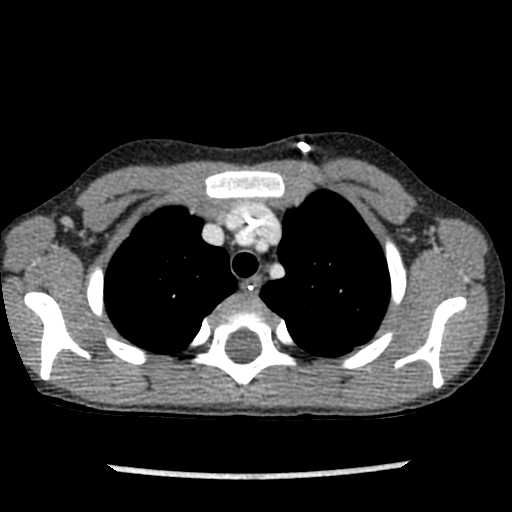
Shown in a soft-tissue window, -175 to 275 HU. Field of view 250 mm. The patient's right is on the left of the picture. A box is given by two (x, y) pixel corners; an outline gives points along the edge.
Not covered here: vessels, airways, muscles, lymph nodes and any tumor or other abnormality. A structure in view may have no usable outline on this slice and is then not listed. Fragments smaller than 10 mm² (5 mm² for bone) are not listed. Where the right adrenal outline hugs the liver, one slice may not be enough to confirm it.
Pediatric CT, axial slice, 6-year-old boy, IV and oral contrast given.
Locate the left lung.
Outline (317, 192) (336, 194) (357, 213) (381, 250) (389, 277) (387, 304) (373, 334) (340, 355) (317, 355) (301, 347) (290, 334) (285, 319) (260, 296) (269, 282) (280, 280) (286, 274) (278, 256) (284, 217).
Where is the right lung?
Outline (165, 208) (182, 208) (201, 221) (200, 238) (206, 244) (225, 251) (229, 271) (235, 280) (235, 288) (202, 317) (193, 338) (182, 349) (169, 353) (141, 347) (125, 337) (110, 318) (104, 300) (106, 273) (112, 259) (143, 220).
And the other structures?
Vertebral canal: (226, 329)-(261, 362)
Esophagus: (240, 276)-(260, 293)
Bone: outline (29, 292) (41, 292) (54, 300) (60, 309) (68, 335) (89, 355) (89, 357) (86, 358) (69, 348) (61, 349) (56, 353) (52, 361) (49, 378) (47, 379) (43, 379) (40, 374) (42, 361) (40, 359) (41, 339) (44, 325) (41, 318) (28, 307) (24, 301) (24, 297); (87, 270)-(103, 314); outline (108, 339) (113, 339) (138, 349) (141, 352) (143, 361) (139, 364) (133, 364) (123, 360) (110, 349) (107, 344); (194, 319)-(210, 344); outline (240, 314) (253, 314) (260, 322) (268, 326) (271, 341) (276, 350) (288, 356) (294, 363) (268, 365) (248, 382) (242, 383) (236, 381) (225, 370) (217, 366) (197, 362) (195, 360) (198, 355) (205, 354) (210, 350) (216, 328) (222, 324) (231, 324) (231, 319) with a hole (242, 325) (247, 326) (258, 334) (262, 347) (261, 354) (248, 364) (236, 364) (224, 352) (227, 335); (206, 171)-(284, 197); (276, 320)-(290, 342); outline (385, 334) (391, 335) (390, 340) (383, 350) (371, 361) (356, 368) (349, 368) (345, 365) (349, 359); (386, 245)-(405, 301); outline (455, 297) (464, 298) (466, 303) (463, 309) (453, 313) (444, 324) (444, 331) (442, 334) (438, 357) (438, 365) (443, 382) (436, 387) (433, 384) (432, 367) (425, 359) (415, 359) (406, 362) (397, 368) (394, 364) (398, 360) (414, 354) (426, 343) (436, 308) (443, 301)
Body surface (skin): outline (333, 131) (358, 134) (384, 146) (430, 187) (476, 218) (488, 233) (503, 272) (505, 306) (488, 356) (464, 385) (428, 407) (376, 419) (314, 415) (289, 419) (127, 415) (56, 399) (37, 386) (20, 355) (1, 303) (1, 228) (61, 191) (101, 156) (128, 142) (164, 138) (239, 147) (297, 134)